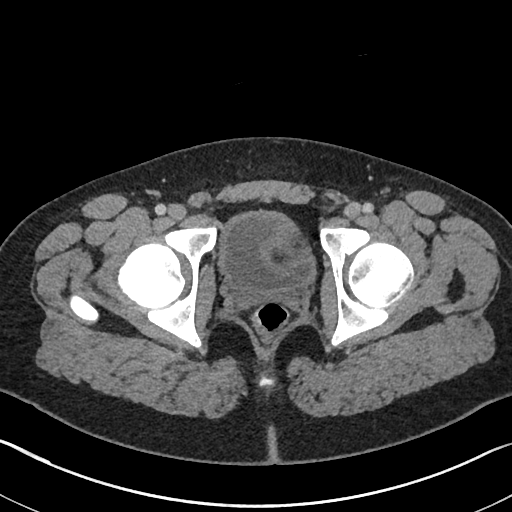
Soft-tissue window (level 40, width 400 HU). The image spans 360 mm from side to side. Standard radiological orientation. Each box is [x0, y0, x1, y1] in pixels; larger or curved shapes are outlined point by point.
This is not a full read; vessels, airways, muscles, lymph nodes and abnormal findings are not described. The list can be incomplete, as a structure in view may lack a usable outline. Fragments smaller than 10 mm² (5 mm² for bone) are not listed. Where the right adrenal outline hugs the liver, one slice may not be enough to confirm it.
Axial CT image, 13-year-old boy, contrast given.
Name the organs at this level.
Large intestine, urinary bladder, rectum, right femoral head and left femoral head.
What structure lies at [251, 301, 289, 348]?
Rectum.
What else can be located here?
Large intestine: outline 298,228 304,234 309,243 305,245 296,255 286,261 278,263 271,261 270,257 272,251 276,247 291,240 296,234
Urinary bladder: outline 253,210 276,211 293,222 293,234 271,249 269,260 275,265 284,264 308,248 316,263 315,278 311,283 288,293 259,296 238,291 224,281 218,263 222,228 233,216
Right femoral head: [70, 295, 97, 320]; outline 147,243 160,243 169,247 178,257 185,277 185,286 181,294 171,304 158,309 147,308 135,303 121,291 117,284 118,271 129,254
Left femoral head: outline 377,242 388,243 400,249 409,259 414,271 413,280 408,290 399,299 384,308 375,308 361,302 353,294 348,283 350,266 356,254 364,247
Other bones: outline 209,227 215,228 216,237 213,247 201,255 197,267 194,327 200,345 195,346 155,324 148,318 148,312 169,307 178,300 184,299 189,295 192,288 193,276 190,261 184,253 166,242 166,235 182,229; outline 323,228 358,229 369,235 369,239 363,245 350,254 344,255 341,270 342,286 344,292 352,301 367,308 382,309 387,313 386,319 379,325 346,338 335,345 332,343 332,337 338,324 338,298 331,259 323,248 320,239 320,232
Skin surface: outline 252,136 316,140 395,162 468,192 510,221 510,397 495,401 431,435 366,455 308,465 228,467 176,461 117,447 75,431 0,392 1,241 33,211 87,182 183,148